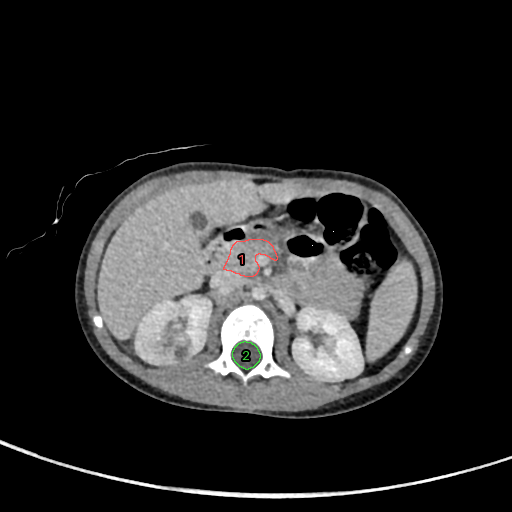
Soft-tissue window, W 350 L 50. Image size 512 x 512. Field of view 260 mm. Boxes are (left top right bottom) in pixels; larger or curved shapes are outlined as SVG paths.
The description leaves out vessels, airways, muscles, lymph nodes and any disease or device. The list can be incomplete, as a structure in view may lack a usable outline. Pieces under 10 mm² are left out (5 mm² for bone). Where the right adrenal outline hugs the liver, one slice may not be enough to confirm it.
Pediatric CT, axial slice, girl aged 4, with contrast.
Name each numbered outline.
1: pancreas
2: spinal canal
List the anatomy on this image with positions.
Liver: outline M242 179L251 180L258 186L271 183L304 186L323 194L297 196L284 203L265 200L242 220L223 225H213L203 210L193 209L187 215V224L199 238L201 284L172 298L154 302L140 316L131 336L125 339L116 337L100 311L97 285L108 247L123 222L135 210L170 190Z
Right kidney: outline M191 294H202L212 302L203 347L187 361L163 366L146 362L134 349L136 330L141 319L158 302L179 301Z
Gallbladder: (189 210 207 230)
Duodenum: outline M238 225L244 227L246 231L245 239L235 240L230 245L225 260L215 272L210 274L204 273L202 262L203 250L219 234L229 228Z; (272 276 289 287)
Large intestine: (212 227 222 235); (268 204 277 211); outline M336 191L347 192L376 206L383 214L395 243L397 259L371 285L341 263L335 247L327 245L320 235L308 231L301 221L293 220L287 213L286 206L294 199L323 197Z
Pancreas: outline M248 239H263L268 241L273 246L277 259L274 260L264 254H257L255 256V260L259 266V269L253 276H244L230 270L223 269L232 245L236 241H244Z
Spinal canal: outline M243 341L251 342L254 344L260 353L259 361L253 367L248 369L239 366L232 357V351L234 347L238 343Z
Stomach: outline M254 220H267L280 224L287 228V233L276 242H272L262 237H250L248 235L246 225Z
Small intestine: outline M296 232H306L321 238L327 247L336 251L339 263L366 284L361 310L354 320L351 321L342 313L328 307L299 305L287 294L291 280L286 273L278 269L279 255L276 244Z
Left kidney: outline M305 307L331 310L345 317L357 336L363 356V370L358 375L337 382L319 381L297 365L292 356V342L295 338L310 339L314 347L323 345L328 354L336 348L338 342L333 335L318 324L305 332L297 328L295 316Z
Spleen: outline M402 258H406L410 262L415 274L417 292L413 313L405 331L395 344L381 356L369 362L366 358V343L372 300L391 269Z
Bones: (94 316 101 326); outline M245 305L257 307L269 320L273 333L271 358L288 376L276 374L264 377L261 374H255L244 380L241 375L233 371L224 375L209 365L222 354L221 333L223 323L235 309Z with a hole M243 338L254 341L260 347L263 355L260 363L246 376L242 374L230 358V351L233 345Z; (406 348 410 352)
Skin surface: outline M182 161L339 170L365 176L389 189L427 235L441 273L439 326L429 352L416 371L396 389L363 407L309 418L182 407L151 397L114 374L91 348L78 318L75 281L80 254L95 221L118 194L145 174Z